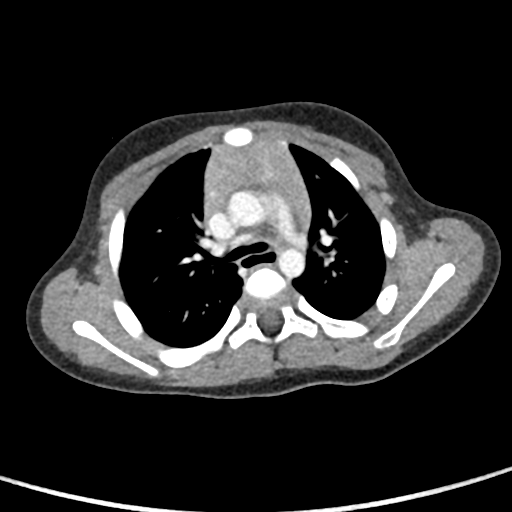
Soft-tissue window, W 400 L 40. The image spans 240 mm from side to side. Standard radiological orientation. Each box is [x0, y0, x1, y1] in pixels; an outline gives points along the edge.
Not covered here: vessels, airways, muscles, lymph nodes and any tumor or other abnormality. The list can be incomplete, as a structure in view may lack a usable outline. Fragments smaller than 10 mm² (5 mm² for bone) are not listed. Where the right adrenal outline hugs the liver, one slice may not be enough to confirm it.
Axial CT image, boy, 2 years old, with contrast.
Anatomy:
Right lung: outline 200,150 209,153 202,174 202,218 196,223 201,233 195,236 195,243 201,251 195,251 181,261 201,262 208,256 221,258 237,248 258,243 265,246 263,252 268,259 247,267 243,265 245,256 237,258 233,262 242,281 241,293 224,323 205,341 178,347 152,337 145,330 124,293 120,264 124,231 133,207 168,167
Thymus: outline 263,139 281,141 299,172 310,205 310,218 305,230 282,191 260,182 247,183 233,191 226,206 205,219 204,180 213,149 219,144 246,145
Esophagus: [240, 250, 277, 269]
Spinal canal: [258, 306, 283, 332]
Left lung: outline 293,147 311,153 340,174 369,211 379,230 383,254 379,290 373,302 354,317 342,319 323,313 294,285 294,281 306,271 309,254 321,260 320,270 327,271 332,278 343,274 334,266 340,252 335,245 340,238 334,230 349,212 338,218 327,205 329,227 322,225 315,237 310,236 312,200 292,152
Bones: outline 78,320 87,322 112,345 133,358 154,368 157,371 157,373 155,375 152,375 110,351 96,341 78,334 73,328 74,322; [108, 211, 124, 271]; outline 114,301 119,301 125,304 131,310 139,322 141,331 137,337 132,336 121,324 114,309; outline 234,306 239,311 239,319 224,337 221,346 218,349 209,351 193,363 182,367 169,366 160,359 159,352 161,350 164,351 176,348 192,348 212,339 226,323; [225, 128, 251, 145]; outline 249,313 255,314 256,325 265,338 265,340 262,341 256,338 249,338 236,348 233,348 230,345 229,339 246,322 246,316; [245, 268, 285, 298]; outline 287,306 289,306 292,309 295,315 316,326 317,331 314,336 311,337 301,332 292,332 286,337 276,340 281,333 285,322 282,308; outline 300,298 302,298 311,307 321,314 335,320 356,322 362,325 366,329 366,331 363,334 355,337 333,337 324,330 320,323 307,315 298,307 298,302; [331, 158, 358, 187]; outline 446,263 450,263 453,265 453,274 428,298 405,324 395,345 388,348 376,347 374,345 374,342 379,337 395,327 407,315 424,294 435,272; [377, 285, 397, 314]; [381, 219, 396, 257]
Skin surface: outline 278,102 317,102 356,116 387,143 420,194 432,202 470,214 489,227 499,247 499,270 479,310 438,347 382,379 359,385 317,385 267,397 216,399 130,393 87,383 53,365 36,348 28,331 28,302 38,281 72,239 82,216 90,182 102,159 127,134 160,118